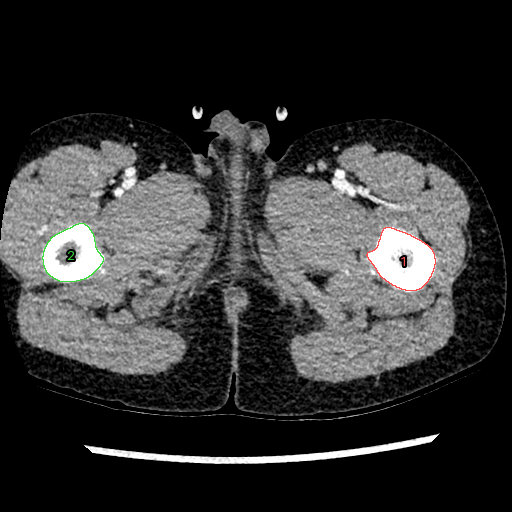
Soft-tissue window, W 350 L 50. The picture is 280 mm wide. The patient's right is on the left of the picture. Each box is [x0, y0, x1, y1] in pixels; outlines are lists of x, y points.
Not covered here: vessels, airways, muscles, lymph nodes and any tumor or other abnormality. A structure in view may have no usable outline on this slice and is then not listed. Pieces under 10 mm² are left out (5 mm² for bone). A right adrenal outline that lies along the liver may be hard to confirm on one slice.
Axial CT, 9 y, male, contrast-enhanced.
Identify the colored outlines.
1: left proximal femur
2: right proximal femur
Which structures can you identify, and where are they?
[{"structure": "right proximal femur", "location": ["outline 78,223 84,223 93,233 95,246 103,257 103,261 91,275 84,279 59,281 46,272 42,259 43,251 52,236"]},
{"structure": "gonad (testis)", "location": ["outline 257,125 262,125 265,127 269,139 266,147 261,152 254,151 248,145 251,131"]},
{"structure": "left proximal femur", "location": ["outline 385,227 410,234 432,249 435,258 434,268 428,281 421,288 405,290 392,285 379,275 368,259 367,252 377,246 381,232"]},
{"structure": "outer skin contour", "location": ["outline 85,113 115,114 149,122 196,148 206,144 210,123 221,113 230,113 263,126 276,151 283,150 311,131 362,119 398,120 433,134 451,147 474,173 499,228 509,277 509,294 492,348 472,367 394,401 356,411 301,417 260,415 231,406 200,413 150,411 91,398 42,381 28,369 20,354 1,298 1,210 31,136 54,120"]}]